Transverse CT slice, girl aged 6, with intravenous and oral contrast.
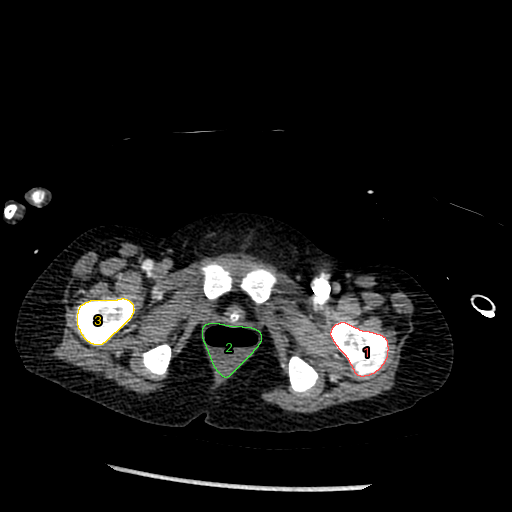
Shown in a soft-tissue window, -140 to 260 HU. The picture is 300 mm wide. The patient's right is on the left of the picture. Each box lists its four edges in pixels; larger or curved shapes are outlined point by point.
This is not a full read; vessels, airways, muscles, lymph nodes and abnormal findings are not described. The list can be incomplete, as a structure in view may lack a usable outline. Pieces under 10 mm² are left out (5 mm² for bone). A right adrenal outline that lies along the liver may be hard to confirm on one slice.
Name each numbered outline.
1: upper left femur
2: rectum
3: upper right femur
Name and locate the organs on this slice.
- Rectum: left=202, top=323, right=261, bottom=377
- Upper right femur: left=77, top=298, right=134, bottom=344
- Upper left femur: left=330, top=322, right=388, bottom=376
- Remaining bones: left=143, top=345, right=171, bottom=374; left=203, top=264, right=231, bottom=298; left=241, top=270, right=275, bottom=302; left=288, top=356, right=317, bottom=391
- Body surface (skin): outline (224, 212) (268, 216) (292, 226) (333, 256) (385, 264) (406, 272) (436, 304) (449, 329) (453, 359) (443, 383) (410, 407) (382, 417) (315, 431) (268, 433) (223, 429) (204, 421) (193, 421) (180, 427) (149, 425) (71, 393) (28, 368) (16, 342) (18, 312) (26, 293) (44, 269) (81, 234) (98, 226) (117, 224) (165, 235) (205, 216)